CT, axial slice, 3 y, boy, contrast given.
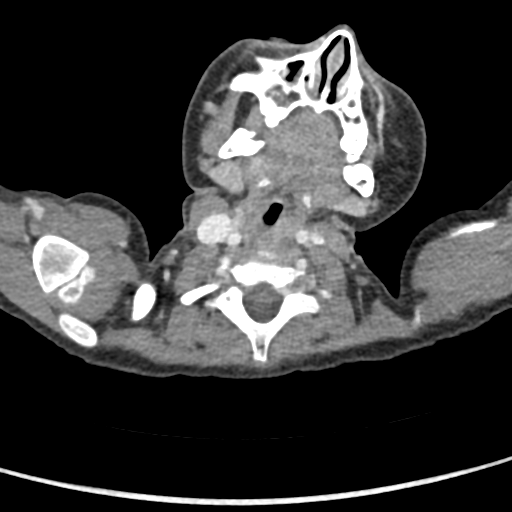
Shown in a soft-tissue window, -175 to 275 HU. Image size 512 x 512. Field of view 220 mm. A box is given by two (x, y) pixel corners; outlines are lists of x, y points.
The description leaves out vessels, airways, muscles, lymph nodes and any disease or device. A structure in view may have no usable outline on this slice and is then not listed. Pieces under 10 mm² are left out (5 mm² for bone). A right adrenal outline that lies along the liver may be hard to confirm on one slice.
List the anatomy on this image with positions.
| Structure | Location |
|---|---|
| Spinal canal | outline (258, 291) (268, 291) (274, 295) (276, 300) (274, 309) (265, 316) (254, 314) (249, 307) (249, 300) (251, 296) |
| Esophagus | (250, 228)-(280, 248) |
| Bones | outline (45, 235) (63, 238) (85, 251) (88, 255) (84, 266) (93, 269) (93, 276) (83, 285) (79, 297) (73, 302) (64, 301) (58, 295) (59, 290) (57, 287) (49, 292) (44, 291) (38, 280) (33, 267) (32, 255) (35, 245); outline (64, 314) (75, 318) (91, 328) (96, 336) (95, 343) (92, 345) (85, 345) (69, 336) (60, 325) (60, 317); outline (143, 284) (148, 284) (152, 287) (155, 294) (154, 301) (148, 312) (143, 317) (136, 320) (133, 318) (132, 315) (134, 297) (140, 286); (181, 283)-(218, 304); outline (249, 261) (302, 270) (302, 274) (282, 288) (290, 293) (301, 292) (312, 296) (318, 305) (316, 311) (292, 316) (274, 334) (265, 350) (264, 361) (254, 358) (252, 343) (247, 334) (218, 307) (208, 304) (234, 286) (242, 293) (241, 301) (245, 312) (255, 322) (267, 323) (278, 314) (285, 297) (282, 288) (276, 288) (265, 280) (245, 285) (230, 271) (236, 265) (243, 265); outline (238, 128) (244, 128) (248, 131) (253, 131) (255, 134) (251, 138) (255, 141) (261, 140) (264, 142) (264, 144) (255, 153) (248, 156) (235, 155) (229, 158) (221, 158) (218, 155) (219, 149); outline (334, 33) (338, 33) (330, 39) (316, 60) (319, 68) (314, 75) (313, 86) (310, 88) (308, 86) (310, 79) (308, 74) (303, 77) (303, 80) (305, 92) (312, 100) (319, 100) (327, 85) (329, 90) (325, 102) (329, 105) (338, 102) (343, 97) (338, 94) (339, 88) (343, 84) (343, 78) (349, 74) (351, 65) (351, 41) (345, 35) (350, 38) (357, 58) (357, 68) (363, 82) (359, 91) (359, 98) (361, 112) (368, 131) (364, 149) (359, 157) (352, 162) (346, 159) (347, 154) (340, 147) (339, 141) (344, 131) (339, 116) (333, 110) (325, 109) (317, 113) (310, 105) (298, 105) (277, 125) (269, 127) (264, 120) (265, 116) (259, 109) (258, 97) (251, 91) (238, 91) (230, 87) (238, 75) (256, 74) (262, 70) (257, 58) (271, 60) (290, 58) (314, 50) (322, 43) (321, 39) (325, 40); outline (358, 163) (363, 163) (367, 165) (372, 171) (373, 189) (367, 197) (364, 197) (353, 186) (350, 185) (344, 179) (343, 176) (343, 168) (345, 166) (352, 166) |
| Skin surface | outline (339, 32) (350, 38) (378, 72) (409, 96) (421, 116) (425, 131) (425, 158) (417, 186) (401, 208) (362, 237) (360, 250) (365, 261) (382, 278) (393, 278) (408, 246) (422, 228) (446, 214) (478, 205) (510, 184) (510, 311) (466, 333) (390, 359) (263, 379) (147, 377) (99, 367) (75, 357) (21, 321) (1, 312) (1, 186) (57, 194) (106, 196) (133, 213) (152, 239) (162, 241) (174, 232) (180, 221) (186, 192) (182, 168) (184, 119) (194, 90) (211, 62) (229, 46) (247, 39) (278, 37) (310, 41) |